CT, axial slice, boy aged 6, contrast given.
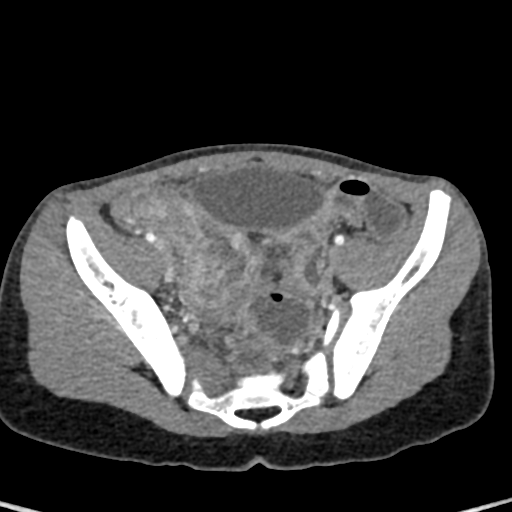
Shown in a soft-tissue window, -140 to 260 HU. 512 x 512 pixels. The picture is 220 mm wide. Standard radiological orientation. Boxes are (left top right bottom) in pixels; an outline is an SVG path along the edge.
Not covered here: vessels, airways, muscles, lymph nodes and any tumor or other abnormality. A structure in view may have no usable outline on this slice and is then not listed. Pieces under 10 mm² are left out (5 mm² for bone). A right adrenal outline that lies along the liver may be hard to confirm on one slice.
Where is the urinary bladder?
Outline M247 162L268 164L316 182L325 190L324 206L305 223L287 231L235 228L215 223L192 200L186 190L187 183L210 172Z; 13.3 cm².
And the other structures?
- Small intestine: outline M150 185L173 188L212 224L244 233L260 250L263 264L258 277L228 307L214 312H201L190 307L181 293L182 251L161 233L144 228L128 229L121 225L119 196L130 188Z; 16.9 cm²
- Large intestine: (110 200 120 222); outline M342 178H360L399 203L405 209V227L392 240L381 242L365 224L355 226L341 215L330 220L323 281L314 298L311 327L302 343L280 357L270 343L246 329L242 319L243 304L256 288L277 284L288 266L291 249L287 244L278 243L276 236L295 230L315 218L327 204V191Z; 18.7 cm²
- Rectum: (229 340 275 373); 2.4 cm²
- Bones: outline M71 218L83 225L105 262L123 280L147 293L159 309L183 360V385L177 394L166 390L116 319L81 278L68 246L66 229Z; outline M319 353L325 358L328 384L326 391L316 404L299 409L288 419L276 425L265 427L262 424L280 412L277 405L237 409L235 414L239 418L254 424L253 427L248 428L230 425L213 413L193 407L189 402L195 384L208 398L217 399L237 389L246 378L267 375H276L280 378L277 389L283 395L299 399L305 393L309 380L305 365Z; (325 313 338 341); outline M434 190L443 192L449 198L439 253L431 267L394 308L354 390L346 397H339L334 392V347L352 313V297L359 292L381 288L395 277L420 238L430 194Z
- Skin surface: outline M231 143H280L328 150L393 170L435 176L462 193L483 232L492 285L494 385L489 403L478 419L441 439L376 461L303 470L232 472L145 465L85 455L35 441L1 425V263L37 205L52 191L66 184L117 172L191 148Z